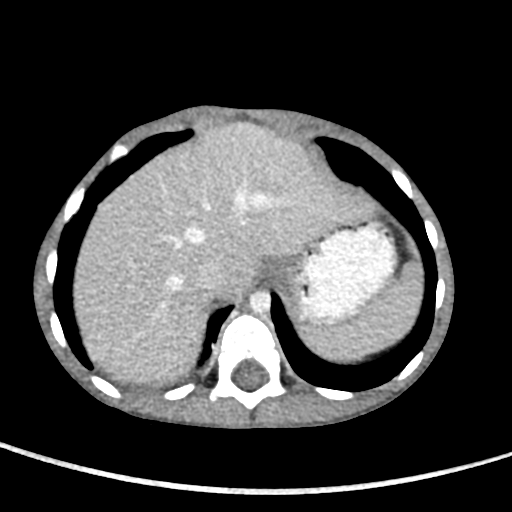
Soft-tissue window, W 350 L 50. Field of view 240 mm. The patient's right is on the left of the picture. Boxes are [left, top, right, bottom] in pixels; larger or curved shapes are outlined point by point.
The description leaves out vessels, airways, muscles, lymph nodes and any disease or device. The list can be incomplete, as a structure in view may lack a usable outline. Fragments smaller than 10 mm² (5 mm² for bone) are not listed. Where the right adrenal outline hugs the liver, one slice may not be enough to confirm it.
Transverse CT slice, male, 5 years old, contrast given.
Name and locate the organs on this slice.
The right lung is at outline 184,133 187,135 185,138 155,152 112,187 95,204 79,238 69,275 68,291 69,311 77,342 86,360 84,361 77,355 68,340 56,308 58,261 66,229 102,176 115,164 155,136; [208, 314, 224, 336]. The liver is at outline 235,121 255,122 293,138 327,175 341,186 369,197 378,210 333,225 293,255 263,257 247,289 237,296 219,297 210,304 193,366 183,379 171,387 157,390 125,387 95,366 80,333 73,282 84,237 101,203 138,170 204,130. The spinal canal is at [233, 359, 268, 391]. Esophagus at [261, 257, 284, 285]. The left lung is at outline 320,140 337,142 362,154 393,181 423,225 435,267 433,311 425,340 394,375 364,389 326,387 304,378 292,366 282,346 272,316 274,302 281,307 295,339 311,356 337,368 368,368 388,361 410,344 426,308 428,272 416,236 366,186 339,175. The stomach is at outline 369,215 381,216 397,240 398,264 389,284 372,306 343,325 327,328 298,323 286,290 287,259 300,253 335,225. The spleen is at outline 408,238 418,253 422,270 422,294 415,318 407,331 387,349 358,359 331,359 311,349 297,328 339,328 367,312 412,260 407,247. Skeleton: [46, 251, 56, 282]; [50, 314, 65, 345]; [64, 188, 83, 219]; [92, 376, 119, 397]; [112, 146, 126, 159]; [165, 384, 193, 399]; outline 242,316 255,318 270,332 274,341 273,348 279,355 278,380 284,390 279,395 266,396 251,408 246,407 233,396 217,396 213,400 210,398 219,379 218,357 222,350 223,334 233,320 with a hole 252,356 269,372 270,381 249,393 236,387 229,378 233,367 241,359; [316, 388, 351, 400]; [393, 170, 412, 196]; [398, 353, 422, 379]; [425, 221, 437, 247]; [436, 279, 444, 307]. Outer skin contour: outline 201,105 296,110 343,126 384,152 407,175 424,199 441,230 449,258 453,284 451,310 441,341 430,361 391,400 357,417 315,427 229,432 167,427 138,419 96,399 77,382 52,350 36,311 33,280 38,252 62,206 121,136 173,112.